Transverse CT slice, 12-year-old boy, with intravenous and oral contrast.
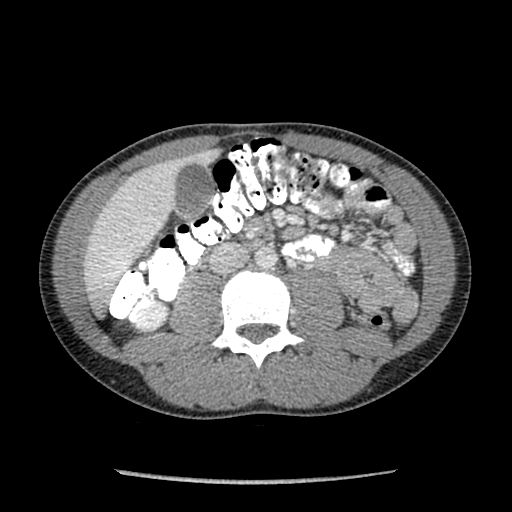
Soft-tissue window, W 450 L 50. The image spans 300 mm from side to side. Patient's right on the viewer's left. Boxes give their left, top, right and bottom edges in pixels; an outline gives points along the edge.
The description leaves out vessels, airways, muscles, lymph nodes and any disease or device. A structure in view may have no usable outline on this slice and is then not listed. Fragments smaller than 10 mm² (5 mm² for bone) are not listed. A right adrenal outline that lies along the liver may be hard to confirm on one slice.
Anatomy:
Liver at outline (210, 149) (221, 149) (211, 162) (188, 161) (177, 169) (173, 203) (163, 225) (124, 270) (102, 316) (96, 315) (86, 293) (83, 264) (88, 238) (106, 203) (139, 170) (157, 162); area 26.9 cm². Gallbladder: left=174, top=163, right=214, bottom=218; area 6.2 cm². Small bowel at outline (367, 178) (390, 191) (395, 204) (403, 209) (405, 220) (417, 239) (412, 254) (415, 270) (407, 284) (417, 294) (419, 303) (415, 317) (406, 324) (394, 320) (391, 306) (358, 306) (331, 279) (281, 250) (292, 240) (318, 233) (342, 244) (379, 253) (388, 233) (388, 227) (381, 220) (358, 211) (323, 218) (302, 205) (303, 200) (330, 190) (341, 192); area 34.0 cm². Large bowel: outline (258, 136) (278, 138) (288, 150) (307, 152) (316, 158) (324, 158) (330, 164) (353, 164) (361, 174) (340, 189) (328, 180) (317, 195) (304, 197) (297, 204) (289, 198) (279, 205) (268, 200) (262, 209) (256, 209) (244, 218) (238, 232) (204, 253) (180, 279) (170, 303) (153, 300) (139, 307) (130, 319) (113, 317) (109, 302) (125, 273) (162, 236) (178, 224) (201, 216) (210, 209) (217, 194) (211, 164) (234, 144); left=355, top=310, right=390, bottom=331; area 48.2 cm². Right kidney at left=132, top=302, right=169, bottom=333; area 3.0 cm². The bone is at outline (246, 270) (264, 278) (278, 278) (284, 284) (289, 294) (290, 309) (284, 326) (300, 339) (296, 343) (286, 344) (278, 351) (270, 352) (259, 365) (247, 353) (236, 352) (227, 346) (220, 347) (214, 343) (224, 329) (221, 304) (224, 287) (235, 275) with a hole (245, 323) (273, 323) (281, 329) (273, 337) (254, 344) (235, 331) (238, 326). Body surface (skin) at outline (276, 122) (323, 124) (354, 132) (402, 156) (437, 186) (461, 223) (471, 264) (467, 305) (454, 334) (441, 352) (409, 381) (366, 405) (340, 413) (187, 419) (159, 413) (123, 398) (98, 382) (71, 357) (46, 316) (40, 294) (39, 261) (42, 242) (53, 215) (70, 190) (91, 169) (146, 136) (190, 124).